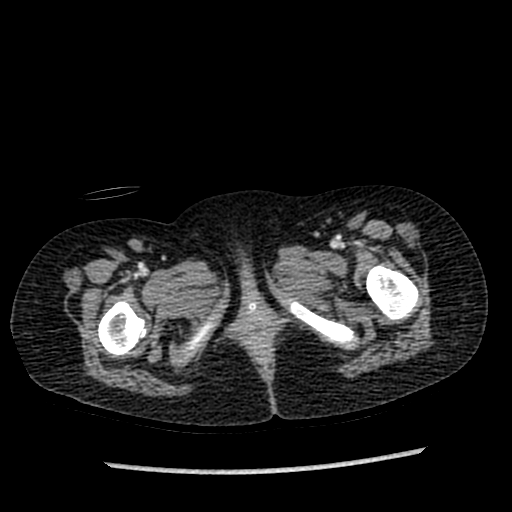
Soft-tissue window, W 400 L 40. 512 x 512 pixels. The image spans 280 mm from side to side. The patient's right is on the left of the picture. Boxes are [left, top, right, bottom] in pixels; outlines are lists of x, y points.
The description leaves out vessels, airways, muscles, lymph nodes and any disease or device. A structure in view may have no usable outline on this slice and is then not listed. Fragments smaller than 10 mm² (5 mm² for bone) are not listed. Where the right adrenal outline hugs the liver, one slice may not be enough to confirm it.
CT, axial slice, 8 y, girl, IV and oral contrast given.
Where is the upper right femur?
Outline 118,302 125,302 138,317 143,319 144,322 143,335 128,351 122,354 114,354 110,352 101,342 98,333 98,326 101,319.
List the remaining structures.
Upper left femur: outline 375,266 381,266 397,272 405,276 414,285 417,291 416,300 413,307 405,316 399,319 391,319 372,298 366,287 366,279 370,270
Remaining bones: outline 293,302 297,302 312,313 324,319 339,323 347,327 351,330 352,337 349,340 345,340 342,342 330,339 327,335 322,333 293,313 291,310 291,304
Body surface (skin): outline 364,185 398,186 427,196 456,220 479,259 487,289 484,332 471,358 446,379 396,401 344,415 306,420 277,419 238,427 197,427 141,419 84,405 45,389 29,373 12,331 12,305 29,263 42,246 60,232 78,224 108,218 169,220 200,200 240,190 308,195